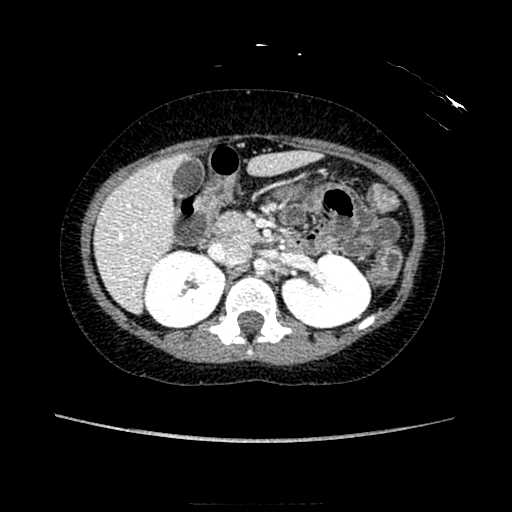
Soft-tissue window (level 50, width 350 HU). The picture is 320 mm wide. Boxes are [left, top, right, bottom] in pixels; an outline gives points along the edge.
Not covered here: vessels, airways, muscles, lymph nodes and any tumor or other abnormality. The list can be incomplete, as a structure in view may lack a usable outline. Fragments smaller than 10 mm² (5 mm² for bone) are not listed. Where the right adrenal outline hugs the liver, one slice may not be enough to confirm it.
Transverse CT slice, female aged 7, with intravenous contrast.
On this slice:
Spinal canal at outline 246,312 254,312 262,317 262,324 258,331 254,333 247,333 240,328 238,318 241,314. The liver is at outline 197,151 197,155 181,159 169,175 172,243 147,268 141,312 135,314 114,299 100,274 94,250 98,214 109,195 139,170 174,155; outline 296,150 316,152 322,154 323,156 315,161 269,176 253,175 247,170 248,162 253,157; 37.4 cm². Gallbladder at outline 188,158 197,159 202,163 204,169 204,176 201,185 193,194 187,197 180,198 177,197 172,191 170,186 170,178 177,165; 4.2 cm². Stomach at outline 291,184 302,184 307,188 307,190 302,196 295,199 280,200 274,197 273,192 276,188; 1.8 cm². Pancreas at outline 231,211 245,215 254,225 258,233 258,238 254,242 245,241 230,235 226,229 217,222 218,218 223,213; 3.3 cm². Duodenum: outline 214,224 220,226 225,231 225,236 220,241 215,243 209,242 206,239 206,235 209,229; 1.1 cm². Small intestine: outline 324,182 349,186 373,215 395,219 400,226 399,237 377,246 363,256 348,255 336,249 325,249 318,255 312,255 292,248 287,240 294,234 315,228 320,217 309,212 305,222 285,225 280,222 278,215 289,204 302,202 313,188; 22.0 cm². Large intestine at outline 221,145 232,146 240,157 232,195 229,201 217,211 199,243 192,246 178,245 174,239 174,220 177,208 181,202 191,200 201,190 208,174 211,153; outline 373,183 382,183 390,188 397,195 399,198 399,206 395,210 386,213 377,213 368,207 365,200 365,192 368,186; outline 386,244 392,244 399,249 402,257 401,265 395,278 390,283 385,285 377,285 372,281 370,277 370,268 375,262 378,250; 20.4 cm². Right kidney: outline 177,251 195,253 207,258 220,269 224,277 223,289 213,310 200,321 182,327 168,326 156,320 148,311 145,302 146,284 153,267 160,259; 18.5 cm². Left kidney: outline 327,254 342,256 357,268 367,281 370,298 366,307 353,319 332,327 315,327 303,323 292,314 282,296 282,288 291,279 312,280 316,277 319,272 318,260; 17.5 cm². Bones: outline 247,278 255,278 268,286 275,301 276,321 282,327 291,330 275,342 269,340 258,341 259,337 265,336 261,332 264,317 253,308 247,309 237,316 237,324 240,331 238,335 243,339 242,343 236,343 233,340 226,344 216,333 209,329 212,326 217,326 222,321 221,318 226,315 226,300 231,288; [359, 316, 373, 328]. Skin surface: outline 225,88 286,90 345,106 382,131 414,164 433,192 445,234 443,268 437,292 427,316 411,340 375,373 352,383 329,386 286,387 257,381 202,387 167,385 131,375 114,366 96,350 76,323 62,286 59,250 64,214 78,184 102,151 145,113 183,96.